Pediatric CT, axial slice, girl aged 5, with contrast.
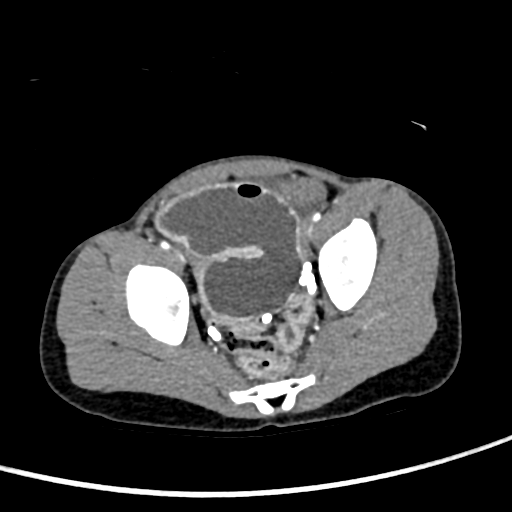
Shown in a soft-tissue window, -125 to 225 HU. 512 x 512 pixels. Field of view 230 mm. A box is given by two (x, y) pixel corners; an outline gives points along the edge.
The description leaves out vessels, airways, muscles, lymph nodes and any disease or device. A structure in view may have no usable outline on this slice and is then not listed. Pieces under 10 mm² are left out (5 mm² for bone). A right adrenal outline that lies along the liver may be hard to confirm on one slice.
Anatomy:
[{"structure": "small intestine", "location": ["outline (297, 178) (317, 180) (326, 190) (325, 196) (318, 201) (291, 205) (299, 221) (302, 256) (297, 287) (287, 302) (271, 313) (228, 319) (217, 317) (202, 301) (198, 286) (199, 267) (195, 258) (180, 243) (157, 230) (155, 219) (158, 211) (173, 199) (200, 188) (243, 180) (275, 186)"], "area": "about 31.4 cm² on this slice"},
{"structure": "rectum", "location": ["outline (210, 319) (219, 320) (242, 335) (267, 335) (273, 337) (277, 344) (276, 352) (279, 355) (286, 354) (288, 356) (289, 362) (287, 367) (280, 375) (272, 378) (257, 376) (246, 371) (213, 337) (208, 328) (208, 320)"], "area": "about 5.0 cm² on this slice"},
{"structure": "large intestine", "location": ["(230, 319)-(269, 333)", "(276, 294)-(314, 352)"], "area": "about 3.8 cm² on this slice"},
{"structure": "skeleton", "location": ["outline (137, 265) (165, 268) (174, 273) (185, 286) (188, 295) (188, 321) (183, 339) (178, 344) (172, 345) (152, 337) (145, 328) (131, 318) (127, 303) (126, 282) (130, 271)", "outline (311, 374) (314, 377) (314, 382) (301, 389) (295, 395) (293, 405) (286, 410) (282, 408) (282, 404) (287, 395) (285, 393) (274, 397) (266, 397) (264, 399) (273, 409) (267, 414) (262, 413) (253, 402) (236, 403) (230, 397) (230, 392) (244, 391) (267, 383) (304, 378)", "outline (355, 218) (362, 219) (369, 225) (375, 239) (376, 259) (366, 290) (349, 309) (341, 310) (331, 300) (323, 283) (319, 271) (319, 255) (325, 243) (346, 228)"]},
{"structure": "outer skin contour", "location": ["outline (250, 154) (293, 158) (344, 174) (390, 180) (409, 188) (430, 205) (449, 238) (460, 305) (461, 346) (457, 363) (448, 378) (425, 394) (385, 403) (346, 417) (229, 433) (121, 423) (83, 411) (64, 400) (53, 390) (43, 373) (39, 340) (46, 299) (65, 258) (89, 237) (125, 219) (155, 190) (183, 170) (217, 158)"]}]